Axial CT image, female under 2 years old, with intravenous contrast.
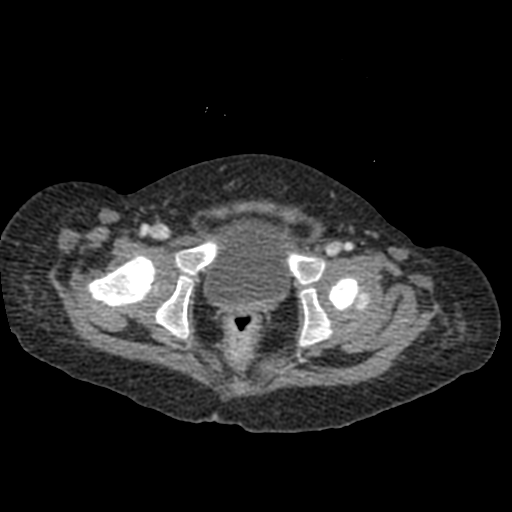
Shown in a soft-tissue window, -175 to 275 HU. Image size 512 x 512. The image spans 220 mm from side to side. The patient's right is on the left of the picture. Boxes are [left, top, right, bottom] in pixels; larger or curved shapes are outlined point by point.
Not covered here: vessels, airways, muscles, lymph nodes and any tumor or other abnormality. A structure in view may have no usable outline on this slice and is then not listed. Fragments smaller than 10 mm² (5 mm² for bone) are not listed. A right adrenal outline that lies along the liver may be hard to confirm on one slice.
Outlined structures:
Urinary bladder at outline 250,217 270,223 284,236 288,252 289,287 276,305 263,310 239,310 213,304 207,299 203,285 216,254 218,234 227,224. Rectum: [222, 312, 262, 370]. The right proximal femur is at [88, 256, 155, 304]. Left proximal femur at [329, 278, 371, 310]. Other bones at outline 181,276 185,276 191,280 191,291 188,297 186,308 188,333 185,337 176,335 162,324 157,322 155,315 158,309 172,296 176,289 178,280; [176, 242, 216, 274]; [288, 254, 324, 284]; [300, 288, 331, 345]. The outer skin contour is at outline 243,153 283,156 317,168 353,190 413,240 457,250 474,261 487,278 499,311 497,337 485,361 435,391 348,425 306,432 266,433 165,415 73,377 38,359 23,347 1,303 4,299 0,239 1,226 26,200 48,186 68,181 133,190 181,168.